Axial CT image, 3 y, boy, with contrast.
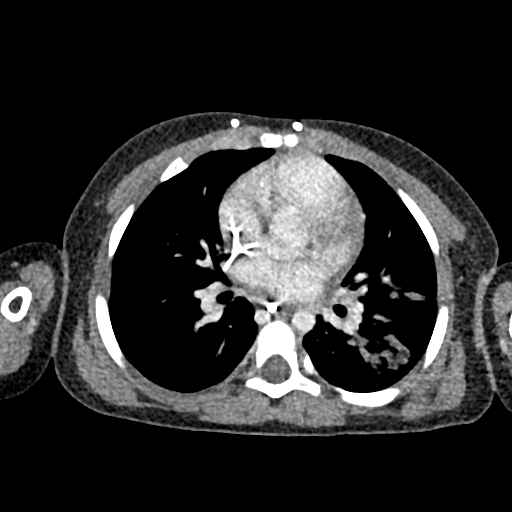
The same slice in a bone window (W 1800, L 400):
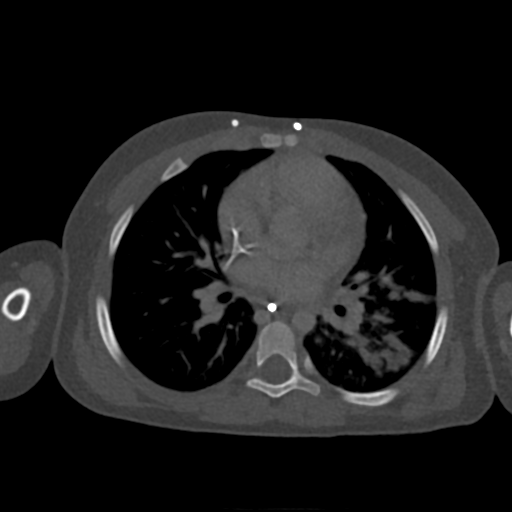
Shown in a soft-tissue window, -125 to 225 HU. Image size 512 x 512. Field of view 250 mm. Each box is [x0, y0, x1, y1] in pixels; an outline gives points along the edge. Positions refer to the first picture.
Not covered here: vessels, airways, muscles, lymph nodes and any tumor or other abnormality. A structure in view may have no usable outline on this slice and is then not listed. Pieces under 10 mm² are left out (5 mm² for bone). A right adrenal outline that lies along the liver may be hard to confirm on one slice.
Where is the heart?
Outline 290,152 313,154 332,166 353,191 363,217 359,250 346,274 330,288 302,297 278,295 243,284 228,262 219,219 222,199 233,182 256,165.
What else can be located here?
Spinal canal: [263, 356, 288, 382]
Right lung: outline 253,148 265,148 270,154 242,171 223,189 217,204 217,228 221,240 213,244 215,255 202,236 197,240 203,255 194,257 193,264 213,272 217,270 226,280 214,279 191,293 199,301 201,311 191,330 197,334 207,324 216,324 226,307 242,298 253,310 251,318 257,327 255,336 243,356 221,380 194,391 165,387 136,367 116,338 110,318 112,267 116,251 132,217 161,184 210,152 with a hole 224,337 226,344 222,353 215,358 217,348; [220, 293, 231, 303]
Left lung: outline 329,156 366,166 393,190 423,234 435,268 436,313 427,345 404,375 375,391 350,391 329,382 317,370 303,345 304,337 320,318 341,333 343,341 355,348 373,368 384,362 387,368 396,370 408,362 411,354 393,333 383,335 382,347 375,350 370,340 360,332 365,312 361,300 368,291 366,280 369,274 366,271 351,274 350,271 364,246 366,213 354,189 327,159 with a hole 382,273 389,275 399,288 397,298 391,298 389,289 380,283 with a hole 409,291 417,291 425,298 413,301 405,295
Esophagus: [258, 294, 291, 320]
Bones: [1, 287, 31, 321]; outline 99,297 101,297 104,300 107,307 111,329 120,351 119,361 116,361 109,353 100,335 96,320 96,300; outline 128,208 132,209 131,215 114,251 110,253 109,245 112,229 121,215; [162, 159, 185, 180]; outline 275,321 284,323 291,330 298,371 318,386 319,391 317,394 314,395 301,389 292,389 278,397 272,397 247,384 252,378 258,378 271,384 278,384 287,380 291,375 290,365 279,354 270,355 260,365 256,362 258,337 267,324; [261, 134, 296, 147]; [304, 358, 311, 370]; [342, 388, 397, 405]; outline 402,193 407,195 415,203 431,226 437,240 437,249 435,251 431,247 420,225 404,202 401,195; outline 443,308 445,308 447,311 447,324 445,333 434,358 429,363 427,363 426,352 428,345 438,315
Skin surface: outline 198,112 241,112 283,119 321,118 361,124 412,144 440,164 463,187 485,217 499,249 497,261 500,264 510,262 511,265 510,409 494,399 486,411 472,421 417,433 280,437 273,434 188,431 95,411 75,399 62,386 51,365 28,389 1,399 1,250 56,238 92,177 115,150 155,124